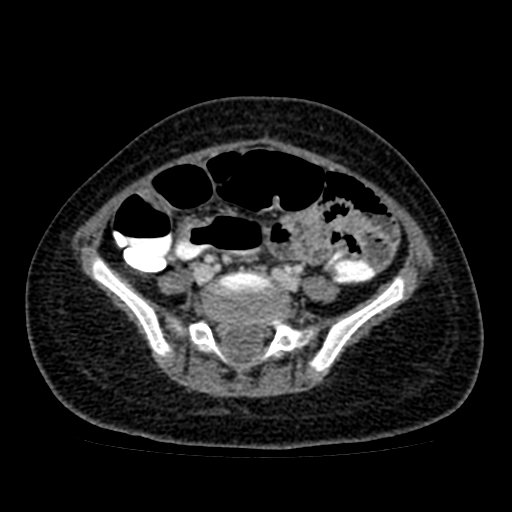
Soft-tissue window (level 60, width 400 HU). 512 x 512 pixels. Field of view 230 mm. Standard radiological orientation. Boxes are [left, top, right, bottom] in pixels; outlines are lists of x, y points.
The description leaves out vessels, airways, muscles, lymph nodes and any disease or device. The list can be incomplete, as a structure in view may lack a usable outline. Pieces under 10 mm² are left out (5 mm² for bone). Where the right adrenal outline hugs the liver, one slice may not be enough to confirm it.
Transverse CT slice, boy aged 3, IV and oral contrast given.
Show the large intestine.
Outline 252,146 292,152 320,165 324,169 324,184 318,199 307,209 291,213 275,207 255,214 219,198 194,210 175,209 172,212 171,246 166,254 158,256 165,260 166,265 158,271 148,272 128,263 123,252 131,246 128,243 118,245 113,234 117,231 111,227 114,209 128,194 174,164 202,163 216,152; outline 219,213 238,214 257,220 263,228 263,248 253,255 234,256 207,247 190,260 180,259 175,252 175,241 183,226 196,218 208,218; [322, 251, 375, 285].
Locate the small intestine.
Outline 328,169 343,170 356,176 380,196 396,217 400,232 397,250 382,270 377,271 366,259 350,256 340,248 319,264 311,266 276,258 269,253 266,222 274,214 304,214 311,210 322,196.
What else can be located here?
- Skeleton: outline 97,260 101,261 120,282 152,309 162,337 169,348 168,351 161,354 153,348 143,325 133,310 115,292 95,277 93,266; outline 201,322 204,323 210,329 214,343 221,355 219,355 213,349 201,348 192,339 189,329 190,326 192,324 197,324; [221, 273, 267, 289]; outline 275,321 297,332 305,332 309,330 313,333 313,336 304,346 296,345 290,350 281,349 275,353 265,356 277,331 274,326; outline 398,278 403,283 402,296 370,316 359,325 341,346 332,361 323,369 316,369 311,363 322,349 333,326 376,300
- Outer skin contour: outline 231,96 296,97 345,112 396,148 430,188 464,251 477,291 483,325 483,350 477,377 464,401 450,414 416,431 366,443 283,451 217,449 159,443 98,427 69,410 51,391 32,355 25,317 28,270 47,227 67,199 144,130 188,106